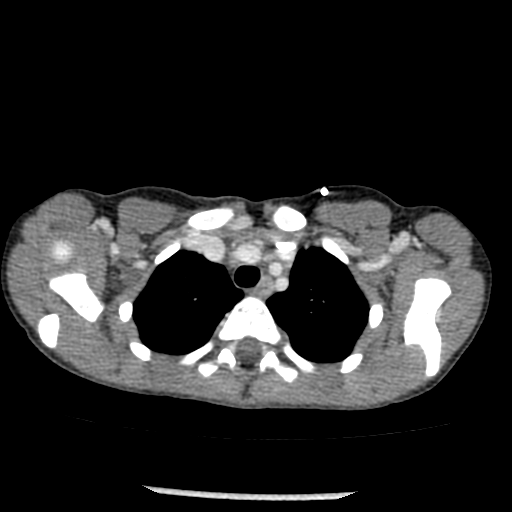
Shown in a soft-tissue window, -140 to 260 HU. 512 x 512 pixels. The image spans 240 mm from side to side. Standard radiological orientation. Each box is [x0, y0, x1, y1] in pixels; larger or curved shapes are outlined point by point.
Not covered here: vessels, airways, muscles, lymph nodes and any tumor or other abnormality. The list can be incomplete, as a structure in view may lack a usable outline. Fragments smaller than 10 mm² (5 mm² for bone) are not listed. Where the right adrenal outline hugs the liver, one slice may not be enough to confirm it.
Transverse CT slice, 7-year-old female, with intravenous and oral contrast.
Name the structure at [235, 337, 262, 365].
Spinal canal.
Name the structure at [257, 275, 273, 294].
Esophagus.
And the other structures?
Right lung: outline 180,250 195,252 224,267 232,283 243,294 223,314 202,345 186,353 174,354 146,345 140,337 133,313 134,303 154,271; about 16.8 cm² on this slice
Left lung: outline 311,247 321,248 347,268 368,306 367,321 351,351 337,361 318,362 299,354 267,305 271,296 289,286 290,272 299,251; about 17.1 cm² on this slice
Skeleton: [38, 314, 59, 347]; outline 72,273 81,273 86,277 85,279 88,287 102,306 102,310 94,321 89,321 80,315 61,295 50,287 51,279 64,274; [55, 243, 68, 258]; [119, 301, 131, 321]; [130, 341, 149, 360]; [155, 241, 179, 263]; [182, 343, 211, 364]; [188, 209, 233, 230]; [198, 363, 217, 376]; [217, 346, 235, 367]; [219, 297, 279, 343]; outline 269,351 272,351 275,354 281,366 291,368 297,372 297,375 290,382 286,381 273,367 266,366 262,371 260,369 259,364 265,354; [274, 206, 306, 231]; [284, 345, 313, 371]; [322, 238, 348, 263]; [341, 353, 362, 373]; [369, 304, 382, 327]; outline 421,278 440,279 450,289 449,295 439,306 438,315 436,316 435,324 441,338 441,351 439,367 430,376 426,375 425,372 426,358 421,347 416,343 407,345 404,338 404,322 413,301 415,283
Outer skin contour: outline 332,185 364,186 405,204 446,210 472,232 488,258 491,290 479,329 446,375 413,398 353,411 243,409 127,392 84,379 51,361 29,339 1,298 1,243 24,212 59,192 71,189 117,192 158,186 198,195 265,199